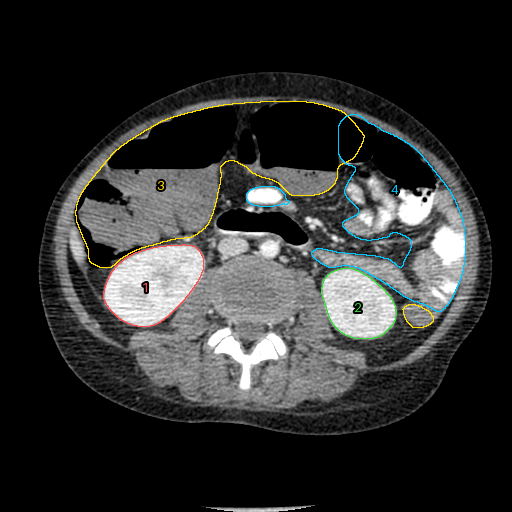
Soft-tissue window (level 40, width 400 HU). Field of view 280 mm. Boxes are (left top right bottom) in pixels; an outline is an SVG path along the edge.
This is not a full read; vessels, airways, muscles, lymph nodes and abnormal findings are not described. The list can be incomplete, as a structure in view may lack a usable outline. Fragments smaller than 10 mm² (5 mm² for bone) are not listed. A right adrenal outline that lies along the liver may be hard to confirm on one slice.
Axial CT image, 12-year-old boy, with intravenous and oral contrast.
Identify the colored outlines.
1: right kidney
2: left kidney
3: large intestine
4: small intestine
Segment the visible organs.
- Liver: (70 226 85 263); 1.2 cm²
- Duodenum: outline M235 206L255 211L281 209L298 221L310 233L312 243L308 247L296 248L275 233L234 234L220 231L214 224L216 216L222 211Z; 7.2 cm²
- Small intestine: (246 186 289 206); outline M350 114L363 117L413 146L455 199L463 220L465 257L455 292L441 311L403 296L357 267H328L311 254L316 248H322L375 255L388 258L400 267L411 246L407 237L396 232L387 237L366 240L355 237L342 226L344 220L358 212L344 193L355 168L346 164L338 154V125Z; 50.5 cm²
- Large intestine: outline M260 101L323 104L344 112L362 132L364 137L357 153L338 167L335 183L328 190L314 195H291L277 182L229 160L220 167V184L211 218L197 234L142 247L111 267H99L89 261L88 249L76 222V204L85 186L116 149L170 117L223 104Z; (402 304 433 327); 79.6 cm²
- Right kidney: outline M182 244L195 246L203 257L201 275L185 299L154 325L137 326L118 318L103 299L106 281L114 267L135 252Z; 18.0 cm²
- Left kidney: outline M341 268H353L367 275L392 299L396 310L395 320L383 334L373 338H354L340 332L330 321L321 294L322 282L327 274Z; 12.0 cm²
- Bones: outline M225 328L229 329L230 335L239 343L240 349L245 356H250L255 347L270 333L277 336L283 342L285 351L282 355L279 354L276 358L264 359L257 363L251 362L249 364V386L247 388H242L240 386V380L242 376L243 364L227 353H216L214 351L216 347L211 346L208 343L209 339L218 330Z
- Skin surface: outline M269 71L315 74L342 80L369 90L405 110L452 155L475 192L487 223L491 243V282L481 316L429 399L409 415L382 427L339 435H304L236 423L172 421L139 413L87 386L65 362L46 321L38 277L42 233L54 197L82 158L121 122L164 96L213 78Z